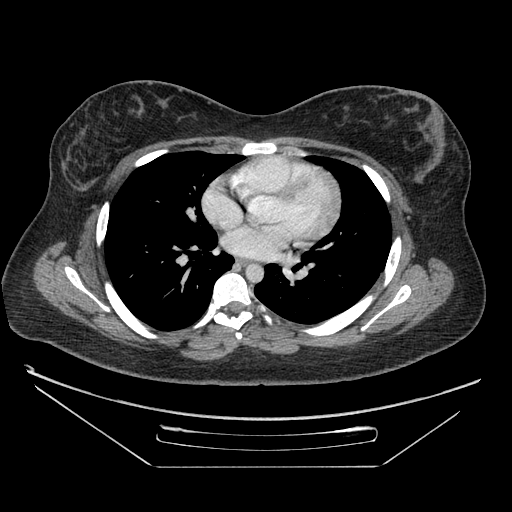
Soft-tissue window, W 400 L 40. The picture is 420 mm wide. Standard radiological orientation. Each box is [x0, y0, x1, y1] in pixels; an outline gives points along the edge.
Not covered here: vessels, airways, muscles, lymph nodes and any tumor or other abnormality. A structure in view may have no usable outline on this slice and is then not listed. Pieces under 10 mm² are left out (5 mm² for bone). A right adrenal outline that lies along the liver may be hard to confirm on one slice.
CT, axial slice, girl aged 13, IV and oral contrast given.
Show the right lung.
Outline 195,151 241,157 213,178 199,199 201,213 217,236 211,253 218,256 224,252 233,258 233,262 213,283 209,302 197,319 179,329 158,329 128,308 110,278 104,252 110,206 137,168 165,154 with a hole 189,205 196,207 198,221 195,224 183,211 with a hole 174,244 184,249 190,258 183,268 174,261 178,255 171,249 with a hole 193,244 199,248 194,252 187,249 with a hole 188,265 192,269 181,293 179,280.
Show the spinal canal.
Outline 232,301 242,302 244,305 244,309 237,313 231,313 228,309 228,305.
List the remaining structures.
Left lung: outline 313,156 339,160 366,174 385,203 391,224 391,244 377,278 352,305 315,323 300,323 265,305 256,296 254,288 264,278 267,264 277,265 289,284 295,286 316,265 314,261 302,264 302,255 328,235 340,217 340,184 331,171 310,158 with a hole 330,241 334,244 327,250 315,249
Heart: outline 263,154 290,156 313,163 329,172 339,188 339,213 331,229 297,259 286,263 252,259 223,248 217,239 218,232 201,206 204,192 217,177 243,160
Esophagus: [237, 258, 249, 266]
Right breast: outline 142,80 178,86 217,102 226,111 222,131 216,135 159,141 130,151 114,166 98,193 89,201 71,201 56,195 48,181 49,158 52,142 60,127 95,93
Left breast: outline 358,86 418,92 438,105 463,141 469,157 468,185 456,211 440,216 415,213 410,209 398,180 370,154 344,143 289,136 281,131 278,116 282,111 331,90
Skeleton: outline 66,267 69,267 76,272 82,285 98,301 106,306 109,309 108,311 103,309 93,298 76,287 71,282 66,274; outline 106,203 108,205 107,223 105,233 98,243 96,240 96,227 100,211; outline 107,284 110,285 125,307 137,321 149,333 153,334 155,336 154,337 146,337 138,333 132,329 118,315 108,299 105,289; outline 158,150 166,151 146,163 136,165 137,160 141,157; outline 228,273 235,273 242,277 248,289 250,302 245,304 240,301 232,300 224,305 221,305 215,310 215,312 223,313 228,319 233,316 237,318 242,312 249,312 251,317 238,329 217,323 213,317 211,317 203,325 197,327 197,324 207,314 210,305 214,302 213,295 216,282; [236, 332, 241, 339]; outline 269,142 275,146 275,150 271,153 244,154 242,152 246,144 259,144; outline 367,297 371,298 367,307 354,320 341,329 332,334 327,335 314,335 307,331 324,324 332,318 345,312; outline 403,285 409,286 411,290 408,297 404,301 392,306 383,312 363,330 362,327 392,301 399,289; outline 365,165 376,172 383,180 389,194 389,200 386,200 384,198 368,175 363,167; outline 398,238 401,242 400,257 394,274 391,279 386,283 386,263 392,245
Outer skin contour: outline 132,80 176,84 246,114 273,114 322,92 365,84 412,90 431,98 451,119 469,154 471,174 465,198 465,227 485,283 485,304 475,327 447,349 402,369 355,381 301,387 192,386 136,379 90,365 46,343 19,335 8,318 1,291 1,275 46,197 54,135 88,97